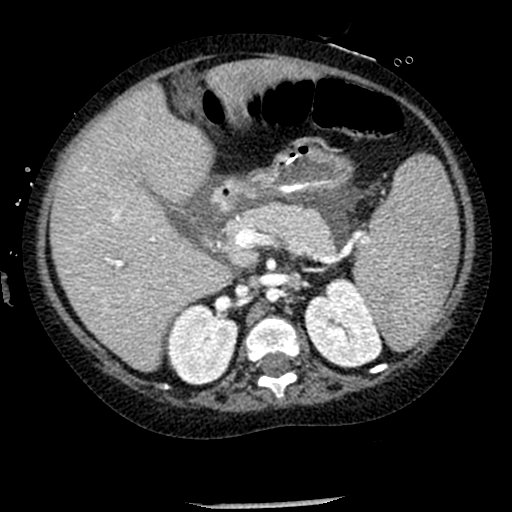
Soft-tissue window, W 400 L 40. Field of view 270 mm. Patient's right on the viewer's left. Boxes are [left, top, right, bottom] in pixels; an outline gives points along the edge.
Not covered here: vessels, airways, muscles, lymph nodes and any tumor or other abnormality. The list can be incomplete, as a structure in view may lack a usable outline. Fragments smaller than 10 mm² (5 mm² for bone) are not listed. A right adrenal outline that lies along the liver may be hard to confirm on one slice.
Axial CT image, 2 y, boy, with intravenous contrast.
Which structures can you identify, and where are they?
[{"structure": "liver", "location": ["outline 155,82 161,85 167,108 174,116 210,136 216,158 205,185 185,203 164,195 142,179 133,183 152,202 174,234 211,261 228,269 233,278 221,289 186,304 174,315 165,332 159,367 145,372 134,368 104,345 80,319 54,266 50,222 60,179 75,149 116,105", "outline 256,58 298,64 322,72 323,75 318,77 312,75 287,76 252,90 250,95 243,100 243,109 249,123 244,126 235,126 229,122 226,106 206,81 206,75 213,67 220,64"]},
{"structure": "right kidney", "location": ["outline 195,304 207,306 218,320 232,319 237,325 235,346 225,371 217,379 203,384 189,384 182,380 171,369 166,354 167,335 172,322 184,309"]},
{"structure": "large intestine", "location": ["[199, 88, 226, 127]", "outline 323,76 348,80 390,95 403,111 404,129 383,138 354,137 320,128 311,118 303,125 280,129 258,123 246,113 244,101 253,91 284,78 316,79"]},
{"structure": "duodenum", "location": ["[210, 179, 242, 217]"]},
{"structure": "pancreas", "location": ["outline 275,201 315,209 327,224 336,247 335,253 320,255 306,247 293,247 272,233 245,227 234,234 233,242 257,251 257,267 251,270 234,266 225,251 227,220 245,210"]},
{"structure": "stomach", "location": ["outline 304,141 311,141 324,150 350,158 353,162 352,174 328,190 303,191 268,199 251,199 241,193 238,186 240,176 252,170 267,168 276,152"]},
{"structure": "spinal canal", "location": ["[262, 352, 288, 375]"]},
{"structure": "left adrenal gland", "location": ["[302, 266, 328, 272]"]},
{"structure": "left kidney", "location": ["outline 337,278 351,282 356,288 382,344 377,357 354,367 343,367 325,358 313,344 305,324 306,308 311,299 324,296 326,285"]},
{"structure": "spleen", "location": ["outline 420,153 435,157 449,182 459,228 458,257 451,285 431,328 414,345 395,350 382,334 353,278 353,270 366,242 370,221 390,193 394,174 406,161"]},
{"structure": "bones", "location": ["[246, 318, 297, 360]", "outline 287,373 293,373 296,377 293,381 288,383 283,388 281,391 282,395 280,396 278,396 269,386 258,384 258,381 262,376 279,378", "[371, 364, 385, 372]"]},
{"structure": "skin surface", "location": ["outline 237,33 326,39 389,68 422,95 446,121 469,156 481,183 490,221 492,257 487,293 477,323 446,372 421,396 383,417 348,425 278,427 221,439 185,439 155,433 121,416 90,390 54,346 30,300 21,254 26,203 40,166 69,121 104,85 145,57 187,40"]}]